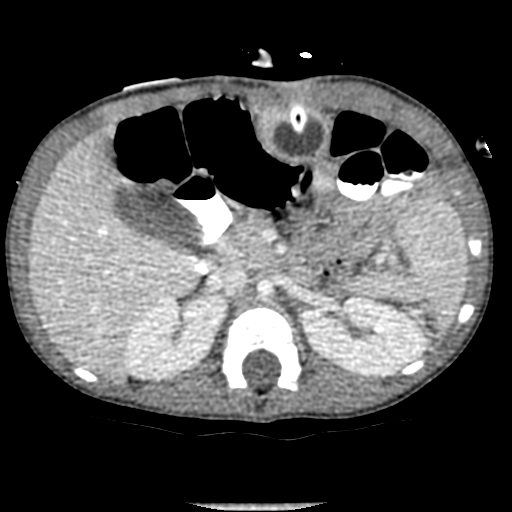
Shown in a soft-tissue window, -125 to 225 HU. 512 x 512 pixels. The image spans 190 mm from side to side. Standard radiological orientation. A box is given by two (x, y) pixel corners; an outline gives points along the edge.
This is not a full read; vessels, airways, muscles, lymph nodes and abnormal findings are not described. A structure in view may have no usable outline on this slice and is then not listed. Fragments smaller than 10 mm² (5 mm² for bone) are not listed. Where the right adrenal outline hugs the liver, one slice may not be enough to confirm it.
Axial CT image, boy, younger than 2 years, IV and oral contrast given.
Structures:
Spinal canal: outline (262, 350) (272, 353) (278, 359) (280, 364) (280, 371) (273, 383) (268, 386) (259, 387) (252, 385) (247, 381) (242, 370) (242, 363) (250, 353)
Liver: outline (94, 130) (98, 132) (99, 156) (116, 185) (111, 202) (114, 217) (128, 228) (191, 256) (200, 271) (199, 282) (190, 293) (159, 297) (132, 320) (121, 350) (121, 365) (127, 379) (122, 384) (111, 383) (72, 364) (59, 351) (38, 317) (27, 275) (28, 235) (38, 200) (61, 157); 30.9 cm²
Gallbladder: outline (123, 185) (158, 190) (187, 209) (203, 229) (204, 242) (201, 248) (192, 253) (185, 251) (145, 234) (120, 220) (114, 213) (113, 199) (116, 190); 5.2 cm²
Spleen: outline (434, 202) (448, 203) (453, 207) (461, 220) (464, 234) (463, 290) (448, 326) (444, 325) (431, 298) (395, 300) (354, 293) (347, 288) (353, 278) (362, 274) (403, 270) (407, 261) (401, 243) (401, 226) (415, 209); 10.2 cm²
Stomach: outline (279, 107) (309, 108) (323, 116) (328, 128) (328, 135) (319, 153) (305, 159) (294, 159) (282, 157) (270, 151) (260, 135) (260, 119) (266, 111); 4.2 cm²
Pancreas: outline (252, 220) (264, 220) (268, 223) (268, 226) (261, 233) (264, 246) (259, 253) (247, 253) (243, 251) (235, 243) (233, 239) (234, 229) (240, 224); 1.3 cm²
Duodenum: outline (219, 243) (232, 244) (240, 252) (253, 258) (283, 253) (301, 244) (326, 244) (345, 254) (350, 264) (350, 273) (340, 284) (316, 287) (258, 266) (238, 265) (221, 269) (213, 268) (208, 264) (206, 257) (209, 250); 5.2 cm²
Small intestine: outline (199, 173) (205, 174) (209, 178) (231, 215) (231, 220) (225, 230) (208, 243) (206, 242) (205, 229) (200, 219) (170, 193) (188, 178); outline (342, 108) (379, 117) (416, 137) (433, 156) (446, 192) (446, 197) (413, 204) (360, 260) (354, 259) (337, 243) (298, 238) (287, 229) (289, 214) (313, 186) (317, 167) (329, 145) (334, 116); 22.1 cm²
Large intestine: outline (219, 92) (248, 100) (259, 140) (270, 154) (282, 160) (311, 165) (313, 175) (309, 186) (287, 206) (272, 212) (243, 207) (227, 199) (211, 178) (199, 171) (174, 187) (124, 181) (116, 172) (108, 142) (110, 130) (119, 119); outline (389, 233) (392, 234) (397, 244) (397, 250) (399, 253) (401, 266) (398, 269) (391, 270) (364, 269) (365, 263) (376, 250) (385, 236); outline (428, 300) (433, 304) (443, 328) (442, 340) (437, 346) (434, 347) (430, 344) (430, 339) (423, 327) (403, 309) (407, 305); 23.1 cm²
Right kidney: outline (208, 294) (221, 294) (227, 303) (227, 312) (207, 355) (189, 369) (163, 379) (142, 380) (130, 376) (124, 367) (124, 349) (139, 316) (168, 296) (177, 300) (182, 312) (192, 298); 8.9 cm²
Left kidney: outline (351, 297) (386, 304) (409, 317) (427, 339) (424, 353) (386, 376) (357, 373) (319, 355) (304, 332) (302, 311) (339, 307); 9.8 cm²
Bones: (75, 368)-(95, 381); outline (259, 307) (278, 313) (292, 330) (291, 341) (296, 348) (300, 368) (294, 390) (278, 385) (282, 365) (276, 354) (264, 347) (249, 351) (242, 360) (241, 373) (246, 383) (244, 387) (231, 388) (223, 371) (224, 352) (228, 344) (230, 327) (241, 314); (403, 361)-(422, 374); (459, 304)-(473, 321); (468, 240)-(480, 254)
Skin surface: outline (258, 70) (285, 77) (326, 74) (368, 77) (405, 92) (445, 124) (477, 174) (492, 223) (492, 282) (487, 306) (475, 333) (459, 356) (421, 389) (387, 409) (352, 419) (271, 423) (186, 419) (120, 407) (81, 393) (54, 374) (31, 349) (20, 331) (1, 275) (1, 270) (5, 270) (1, 224) (31, 154) (43, 137) (68, 115) (129, 86) (153, 80) (234, 76)